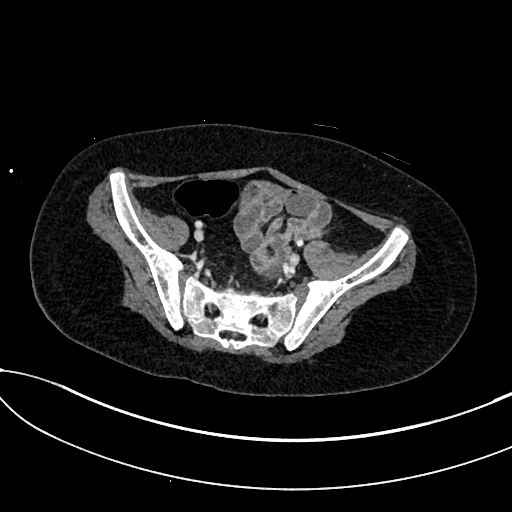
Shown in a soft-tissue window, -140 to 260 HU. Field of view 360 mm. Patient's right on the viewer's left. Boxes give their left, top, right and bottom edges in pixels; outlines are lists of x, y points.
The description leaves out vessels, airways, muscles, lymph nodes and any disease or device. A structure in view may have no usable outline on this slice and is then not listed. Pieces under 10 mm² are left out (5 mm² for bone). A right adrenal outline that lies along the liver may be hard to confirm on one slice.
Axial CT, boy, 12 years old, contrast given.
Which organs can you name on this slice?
Large bowel and small bowel.
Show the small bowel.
Outline (251, 180) (272, 182) (306, 192) (326, 201) (331, 207) (331, 221) (324, 228) (322, 237) (291, 239) (288, 243) (291, 248) (289, 258) (270, 265) (259, 275) (254, 271) (249, 255) (241, 249) (233, 228) (242, 191) with a hole (283, 206) (288, 213) (306, 217) (290, 217) (282, 233) (280, 228) (285, 217) (282, 214) (272, 220) (264, 236) (260, 231) (261, 226).
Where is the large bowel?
At left=173, top=177, right=240, bottom=219.
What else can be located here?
Bone: outline (116, 172) (123, 174) (131, 206) (145, 232) (159, 247) (173, 254) (182, 265) (177, 271) (177, 281) (179, 312) (183, 324) (177, 329) (172, 326) (166, 316) (145, 256) (128, 237) (118, 221) (110, 181) (110, 175); outline (190, 277) (219, 294) (227, 293) (229, 290) (232, 294) (240, 296) (254, 295) (264, 298) (292, 294) (296, 300) (291, 326) (270, 345) (254, 343) (240, 348) (235, 348) (231, 343) (225, 347) (212, 337) (198, 335) (184, 312) (186, 281) with a hole (208, 301) (214, 302) (222, 310) (222, 318) (214, 320) (203, 314) (203, 306) with a hole (260, 312) (268, 314) (269, 326) (266, 329) (256, 328) (247, 322) (251, 316) with a hole (221, 329) (240, 331) (247, 338) (243, 342) (223, 340) (217, 334); outline (396, 228) (407, 235) (407, 240) (394, 260) (378, 274) (343, 292) (303, 340) (295, 348) (288, 349) (284, 339) (294, 327) (296, 318) (310, 291) (308, 284) (315, 280) (333, 281) (350, 274) (369, 261) (381, 249)
Body surface (skin): outline (193, 124) (233, 124) (324, 136) (382, 158) (436, 192) (463, 225) (476, 271) (471, 317) (447, 355) (421, 375) (390, 387) (342, 395) (258, 397) (226, 393) (179, 379) (155, 377) (90, 351) (61, 334) (40, 308) (30, 276) (32, 234) (54, 181) (71, 159) (96, 142) (121, 134)